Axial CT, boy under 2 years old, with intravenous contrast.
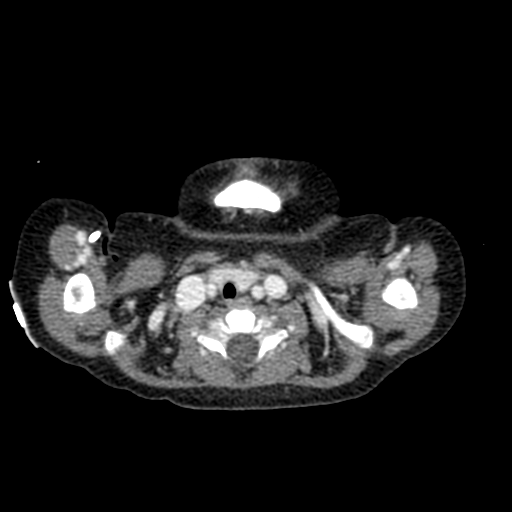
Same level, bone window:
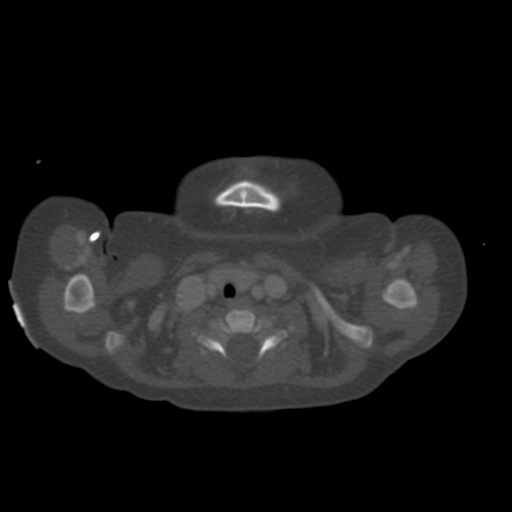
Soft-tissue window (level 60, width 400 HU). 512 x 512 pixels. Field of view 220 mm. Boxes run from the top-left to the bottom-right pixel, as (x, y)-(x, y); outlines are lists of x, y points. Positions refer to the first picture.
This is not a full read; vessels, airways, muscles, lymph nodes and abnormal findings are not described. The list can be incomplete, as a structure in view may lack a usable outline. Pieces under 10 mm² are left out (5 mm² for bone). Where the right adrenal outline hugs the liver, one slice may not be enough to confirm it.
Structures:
The vertebral canal is at (227, 334)-(258, 363). Esophagus: (235, 295)-(252, 308). Bone at (63, 273)-(95, 313); (105, 332)-(122, 352); outline (233, 309) (250, 310) (255, 316) (253, 324) (255, 326) (260, 319) (270, 322) (270, 324) (268, 326) (263, 325) (259, 331) (255, 332) (237, 331) (232, 333) (226, 333) (225, 335) (227, 338) (223, 342) (226, 354) (225, 356) (223, 356) (218, 351) (213, 351) (206, 347) (198, 340) (198, 337) (202, 335) (212, 337) (220, 341) (222, 340) (223, 339) (218, 333) (218, 329) (216, 327) (213, 327) (212, 325) (215, 322) (221, 320) (226, 326) (228, 324) (225, 317); (214, 180)-(280, 211); (258, 330)-(287, 358); outline (314, 288) (316, 288) (320, 292) (330, 307) (342, 320) (351, 324) (365, 326) (371, 331) (372, 340) (371, 344) (368, 347) (363, 347) (359, 343) (349, 338) (336, 327) (330, 318) (324, 316) (321, 310) (322, 309) (314, 294); (382, 279)-(417, 309). Body surface (skin) at outline (242, 156) (272, 156) (316, 165) (328, 175) (342, 203) (353, 212) (390, 217) (424, 216) (445, 226) (461, 250) (466, 290) (459, 315) (443, 337) (363, 395) (326, 405) (261, 411) (191, 409) (142, 397) (99, 381) (49, 354) (28, 337) (16, 316) (10, 286) (18, 239) (26, 219) (36, 207) (55, 198) (73, 198) (109, 214) (161, 211) (175, 201) (184, 181) (193, 171) (216, 160).